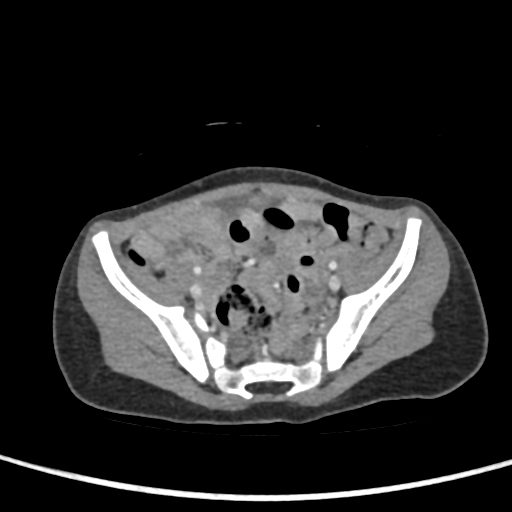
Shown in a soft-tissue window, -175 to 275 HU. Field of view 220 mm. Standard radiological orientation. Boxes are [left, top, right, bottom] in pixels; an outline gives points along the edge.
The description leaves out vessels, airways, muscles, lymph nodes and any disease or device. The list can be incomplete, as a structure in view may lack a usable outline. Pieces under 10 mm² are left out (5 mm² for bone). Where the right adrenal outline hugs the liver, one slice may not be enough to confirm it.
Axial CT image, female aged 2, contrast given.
Anatomy:
Small bowel at outline 281,200 317,203 320,213 315,223 300,231 291,255 273,283 281,295 278,311 239,279 243,270 257,263 251,255 240,257 232,278 216,294 210,312 202,300 203,270 200,265 161,261 150,267 138,267 127,258 129,242 137,232 178,213 204,205 222,209 260,208 with a hole 181,236 191,237 209,248 214,253 214,260 208,263 195,251 182,256 168,256 165,245. Rectum at outline 233,282 241,283 254,291 265,301 273,313 273,328 260,339 244,339 233,335 224,329 216,318 214,313 216,298 225,286. Large bowel: outline 329,202 382,223 389,236 388,246 383,253 371,258 332,259 327,264 321,304 310,319 305,335 291,353 275,356 269,336 283,307 284,269 294,255 301,233 320,221 322,206. Bone at outline 101,231 107,233 117,264 134,286 160,305 183,308 183,317 199,340 208,371 203,381 198,380 178,361 153,321 110,282 92,241 92,238; [195, 313, 208, 331]; outline 210,337 224,345 223,366 234,373 245,366 264,361 301,367 314,359 316,345 320,342 321,356 318,363 321,371 319,381 312,387 291,395 287,393 295,385 293,381 274,379 246,383 243,388 251,394 249,398 229,393 219,386 214,376 216,370 211,365 206,352 206,343; outline 409,218 421,221 411,269 376,310 355,347 342,364 337,369 329,370 326,337 339,317 342,301 350,295 370,288 389,269 402,246. Body surface (skin) at outline 243,166 299,170 346,188 410,198 430,208 461,246 481,297 487,323 487,348 474,374 454,390 437,397 376,403 302,425 173,423 105,411 80,399 60,370 54,350 52,320 60,272 82,229 105,212 141,202 207,174.